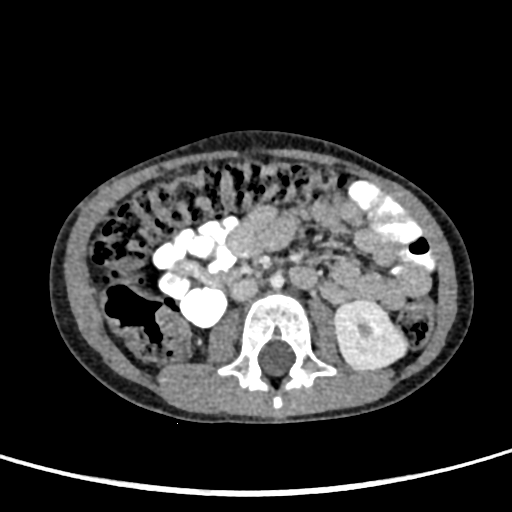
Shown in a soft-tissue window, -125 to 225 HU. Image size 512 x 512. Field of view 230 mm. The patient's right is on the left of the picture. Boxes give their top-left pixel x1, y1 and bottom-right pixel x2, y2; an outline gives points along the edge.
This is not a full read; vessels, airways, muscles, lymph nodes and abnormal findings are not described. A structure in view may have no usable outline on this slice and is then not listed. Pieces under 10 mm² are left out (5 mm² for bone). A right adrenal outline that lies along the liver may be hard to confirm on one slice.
Axial CT, girl aged 4, contrast given.
Outlined structures:
| Label | Position |
|---|---|
| Large bowel | outline [286, 158, 338, 168, 349, 174, 351, 181, 345, 188, 322, 193, 310, 200, 266, 203, 187, 225, 160, 241, 145, 267, 146, 280, 155, 293, 169, 296, 177, 303, 179, 312, 193, 330, 193, 344, 189, 356, 181, 361, 154, 366, 140, 360, 114, 336, 102, 311, 102, 289, 98, 272, 89, 259, 89, 249, 103, 222, 122, 202, 184, 169, 228, 161]; outline [420, 297, 429, 298, 433, 302, 436, 309, 436, 319, 433, 331, 426, 344, 422, 348, 415, 350, 411, 347, 406, 337, 399, 329, 397, 324, 397, 316, 399, 312, 413, 299] |
| Small bowel | outline [357, 179, 370, 182, 384, 191, 420, 224, 435, 257, 433, 285, 427, 293, 412, 296, 400, 308, 389, 310, 367, 297, 354, 297, 334, 306, 320, 293, 298, 288, 288, 274, 288, 268, 293, 264, 320, 266, 349, 259, 366, 271, 374, 268, 363, 252, 319, 224, 307, 227, 296, 240, 280, 250, 234, 264, 220, 282, 227, 305, 219, 319, 209, 327, 192, 324, 181, 311, 179, 301, 161, 290, 153, 255, 161, 243, 181, 230, 232, 215, 244, 216, 264, 206, 313, 202, 348, 189] |
| Left kidney | outline [352, 300, 368, 300, 378, 304, 384, 310, 406, 342, 407, 349, 401, 357, 387, 365, 370, 370, 356, 369, 345, 361, 336, 337, 335, 316, 342, 304] |
| Bone | outline [276, 294, 289, 297, 299, 304, 307, 320, 312, 353, 334, 372, 330, 375, 318, 375, 308, 386, 288, 387, 291, 380, 290, 370, 296, 360, 295, 352, 283, 339, 269, 340, 257, 354, 260, 379, 265, 388, 251, 389, 243, 386, 235, 375, 221, 374, 220, 370, 240, 356, 244, 326, 253, 304]; x1=274 y1=397 x2=281 y2=407 |
| Body surface (skin) | outline [252, 129, 312, 136, 362, 154, 424, 191, 457, 229, 467, 251, 473, 279, 470, 322, 460, 345, 447, 363, 403, 399, 361, 415, 307, 423, 240, 425, 185, 421, 142, 408, 110, 390, 76, 359, 62, 338, 50, 302, 50, 261, 60, 229, 80, 201, 109, 178, 155, 155, 207, 136] |